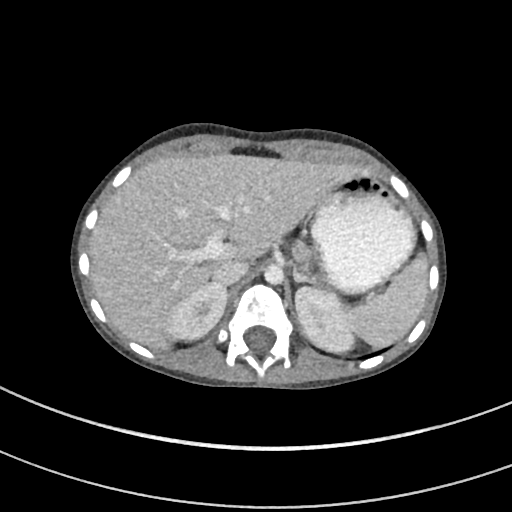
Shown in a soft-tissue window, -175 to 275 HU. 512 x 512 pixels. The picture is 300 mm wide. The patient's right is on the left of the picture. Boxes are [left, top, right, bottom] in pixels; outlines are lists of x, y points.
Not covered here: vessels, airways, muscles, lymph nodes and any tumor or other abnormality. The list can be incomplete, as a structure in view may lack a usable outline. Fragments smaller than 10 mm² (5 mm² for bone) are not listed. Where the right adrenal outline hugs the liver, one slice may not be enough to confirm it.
Transverse CT slice, girl aged 9, with contrast.
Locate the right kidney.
Outline 212,281 222,284 227,294 224,311 219,320 207,332 193,341 177,342 169,339 163,330 164,319 168,312 181,299.
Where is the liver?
Outline 217,154 352,165 367,173 348,176 332,186 294,227 254,259 217,264 204,283 179,298 163,317 162,332 173,343 171,347 166,350 148,347 117,328 94,291 90,246 98,216 109,196 144,164 165,156.
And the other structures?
- Spinal canal: outline 252,326 265,326 273,331 275,334 275,339 273,345 268,350 254,351 248,347 244,339 244,332
- Spleen: outline 420,251 426,254 428,262 428,288 423,307 416,320 399,339 373,350 351,328 347,318 348,309 359,300 390,284
- Stomach: outline 360,175 380,179 399,197 413,220 418,239 409,257 384,284 366,293 347,295 335,289 324,275 310,238 309,224 315,208 330,191 345,180
- Pancreas: outline 296,239 302,240 311,250 314,263 314,266 311,270 305,268 299,263 292,253 290,247
- Left adrenal gland: outline 292,261 296,263 297,268 301,273 307,275 322,286 302,281 295,281 292,277 291,272
- Left kidney: outline 302,286 324,290 336,297 345,306 347,324 357,341 352,349 343,353 326,351 316,346 309,339 300,325 295,306 295,293
- Skeleton: [79, 253, 88, 274]; [85, 210, 97, 228]; [91, 299, 105, 321]; [113, 167, 130, 186]; [130, 342, 152, 357]; [218, 330, 227, 341]; outline 256,285 270,288 277,294 291,324 287,348 289,366 284,367 285,358 280,357 270,364 261,376 245,357 251,356 260,367 263,366 268,357 273,359 275,357 270,350 277,336 270,327 261,324 248,327 242,334 248,350 243,354 238,354 233,365 229,365 226,361 231,340 228,325 236,312 242,295; [360, 356, 382, 368]; [390, 176, 408, 197]; [408, 320, 425, 342]; [421, 221, 432, 240]; [429, 266, 438, 288]
- Outer skin contour: outline 197,122 260,132 296,128 338,132 373,147 412,183 439,223 446,270 437,316 428,335 414,352 380,373 328,387 216,387 183,381 144,367 121,354 102,337 84,311 72,278 70,251 78,216 98,184 134,149 165,130